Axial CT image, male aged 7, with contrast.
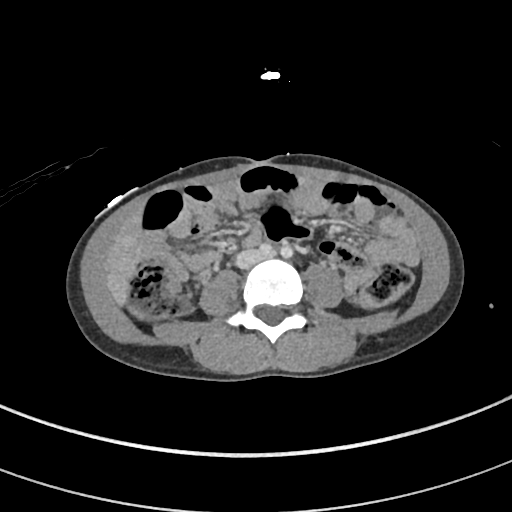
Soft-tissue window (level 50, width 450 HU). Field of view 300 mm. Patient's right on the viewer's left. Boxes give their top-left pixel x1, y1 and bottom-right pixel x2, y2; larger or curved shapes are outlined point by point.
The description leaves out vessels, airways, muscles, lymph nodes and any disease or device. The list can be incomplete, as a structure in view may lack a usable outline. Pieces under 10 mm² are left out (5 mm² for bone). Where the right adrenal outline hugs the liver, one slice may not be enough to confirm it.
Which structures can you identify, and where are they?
The liver is at outline [141, 202, 143, 203, 139, 213, 140, 238, 138, 250, 129, 273, 125, 299, 123, 305, 120, 306, 112, 295, 108, 284, 108, 259, 120, 228, 134, 208]. The small bowel is at outline [263, 164, 307, 178, 375, 186, 392, 200, 395, 213, 403, 217, 413, 231, 419, 250, 418, 263, 409, 266, 390, 259, 382, 260, 372, 276, 348, 294, 344, 288, 344, 276, 346, 273, 365, 272, 370, 267, 371, 260, 364, 248, 378, 235, 376, 225, 371, 221, 358, 221, 353, 207, 340, 216, 311, 215, 294, 208, 283, 194, 277, 192, 269, 193, 264, 202, 250, 209, 241, 208, 235, 200, 236, 215, 217, 207, 215, 212, 220, 217, 220, 224, 214, 230, 185, 238, 170, 234, 166, 237, 165, 242, 174, 255, 178, 251, 189, 255, 206, 250, 222, 254, 220, 260, 212, 261, 199, 271, 187, 268, 171, 270, 159, 256, 150, 252, 138, 256, 141, 212, 149, 195, 169, 188, 179, 191, 191, 184, 222, 182]; x1=242 y1=223 x2=261 y2=247. Large bowel: outline [146, 254, 158, 257, 171, 272, 187, 271, 188, 277, 180, 283, 180, 286, 189, 299, 190, 311, 175, 317, 153, 321, 140, 319, 128, 311, 125, 302, 132, 270, 136, 260]; x1=259 y1=200 x2=313 y2=243; x1=317 y1=239 x2=369 y2=272; x1=356 y1=261 x2=415 y2=309. Bone: outline [269, 259, 281, 260, 297, 272, 302, 285, 302, 294, 294, 304, 257, 304, 251, 309, 252, 314, 269, 326, 276, 326, 285, 318, 295, 314, 305, 319, 305, 323, 300, 328, 287, 329, 273, 342, 258, 329, 247, 328, 241, 323, 233, 325, 228, 322, 238, 312, 244, 313, 246, 311, 247, 303, 243, 295, 249, 273, 255, 266]. Body surface (skin) at outline [286, 154, 314, 154, 352, 164, 409, 190, 442, 217, 461, 250, 463, 285, 454, 310, 435, 332, 397, 355, 330, 375, 269, 376, 238, 381, 211, 381, 152, 373, 109, 357, 86, 338, 68, 303, 66, 277, 79, 239, 108, 203, 127, 191, 203, 160, 235, 156, 264, 164].